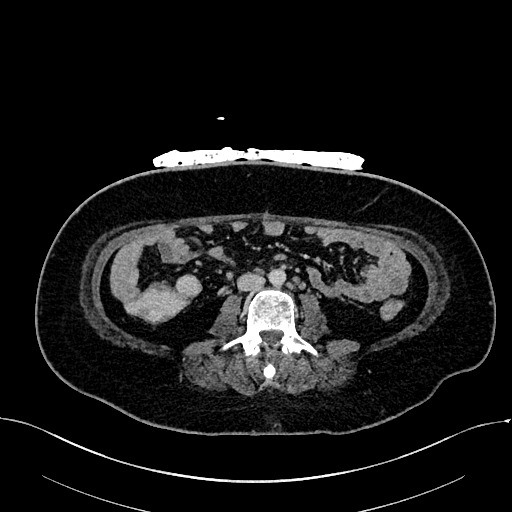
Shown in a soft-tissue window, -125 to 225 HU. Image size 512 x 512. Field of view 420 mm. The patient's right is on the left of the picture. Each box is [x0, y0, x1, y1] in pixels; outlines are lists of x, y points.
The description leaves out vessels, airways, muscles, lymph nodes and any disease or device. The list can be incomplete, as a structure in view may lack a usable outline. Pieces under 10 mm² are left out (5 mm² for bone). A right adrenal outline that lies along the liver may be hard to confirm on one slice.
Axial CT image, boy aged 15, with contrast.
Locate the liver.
Outline 130,242 133,243 133,249 125,289 125,296 122,301 115,297 112,293 110,287 110,273 112,264 119,250 124,245.
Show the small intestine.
Outline 164,230 171,230 176,236 182,237 191,251 199,249 199,246 190,239 191,236 199,238 205,249 220,245 223,254 235,260 236,266 233,267 208,253 194,257 182,264 165,262 161,257 159,246 156,243 150,243 141,252 138,261 136,285 140,289 140,292 135,297 123,301 131,276 135,244 145,234; outline 186,274 193,275 201,284 202,289 195,296 186,295 176,289 177,280; [198, 224, 212, 233]; [231, 221, 245, 231]; outline 263,220 283,223 285,226 284,231 281,234 268,233 262,227 261,223; [275, 253, 285, 259]; outline 306,226 354,229 394,243 401,249 410,265 408,287 402,293 391,294 383,300 369,303 345,294 335,297 325,295 311,284 309,267 315,268 326,284 332,285 342,279 360,285 365,267 376,266 380,259 377,255 358,249 345,241 323,245 316,235 305,231.
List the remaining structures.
- Large intestine: outline 158,280 168,282 175,291 182,295 190,296 192,300 171,319 153,325 138,316 128,313 124,305 137,300 151,283; [218, 286, 227, 295]; [226, 271, 233, 279]; outline 389,298 401,299 404,301 404,304 395,316 386,321 381,317 380,308 383,303
- Skeleton: outline 267,290 279,291 291,298 295,331 315,350 315,353 303,348 298,352 288,351 285,353 282,350 283,344 281,342 284,333 282,330 275,328 259,331 261,341 257,345 259,350 254,355 247,355 240,341 224,347 245,334 247,331 249,305 257,294; [264, 364, 275, 377]
- Outer skin contour: outline 227,145 243,150 248,147 296,148 359,154 365,159 362,173 378,174 416,188 448,208 475,241 493,289 495,331 485,358 476,367 447,379 428,399 402,415 343,435 181,433 141,423 65,383 46,362 34,323 40,273 62,225 95,192 124,178 153,172 156,169 151,160 163,152 174,148 182,151